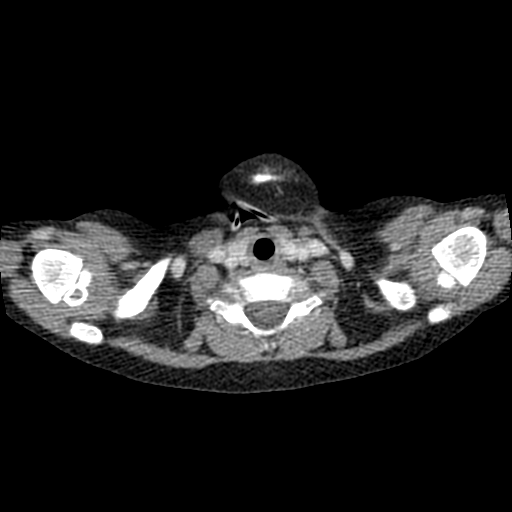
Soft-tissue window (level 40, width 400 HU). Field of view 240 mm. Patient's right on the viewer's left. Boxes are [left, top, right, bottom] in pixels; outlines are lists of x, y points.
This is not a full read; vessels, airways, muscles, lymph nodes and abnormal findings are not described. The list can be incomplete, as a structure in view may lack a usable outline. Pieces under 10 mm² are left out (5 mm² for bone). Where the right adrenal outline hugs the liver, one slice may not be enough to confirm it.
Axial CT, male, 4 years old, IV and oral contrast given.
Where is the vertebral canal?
At [244, 301, 288, 328].
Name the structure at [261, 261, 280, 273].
Esophagus.
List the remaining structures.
Bone: outline 46,249 62,250 80,258 81,269 90,273 90,281 85,287 87,295 80,304 69,305 62,298 53,303 39,288 33,276 32,263 36,255; [70, 323, 101, 342]; outline 164,260 168,261 163,276 148,299 144,308 131,316 118,316 116,314 116,311 118,309 119,300 137,284 152,266; outline 216,300 228,305 240,304 244,315 255,328 264,332 270,330 273,331 270,333 255,334 239,322 231,323 223,317 218,317 217,314 211,309 211,305; [240, 274, 294, 301]; outline 313,296 316,296 321,302 315,305 307,314 302,316 296,316 284,327 281,327 287,313 293,304 305,301; [378, 280, 414, 309]; [429, 307, 448, 321]; [432, 226, 485, 287]
Body surface (skin): outline 262,154 284,156 298,164 309,175 321,196 336,208 351,208 393,195 435,200 476,195 499,198 510,210 510,294 455,336 407,363 340,381 258,393 174,388 123,377 55,347 19,324 2,303 2,224 26,219 70,218 101,209 123,211 155,223 174,222 205,210 213,202 221,179 230,169